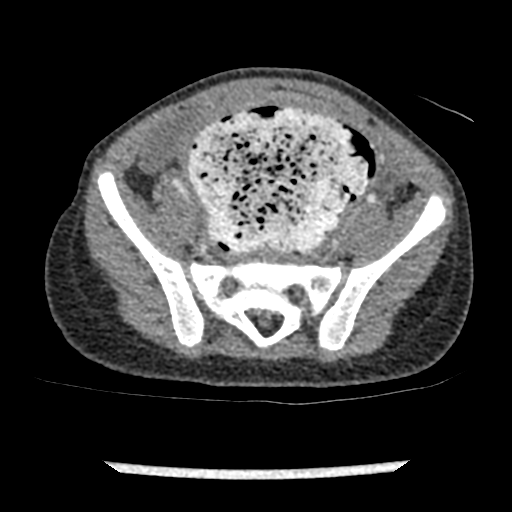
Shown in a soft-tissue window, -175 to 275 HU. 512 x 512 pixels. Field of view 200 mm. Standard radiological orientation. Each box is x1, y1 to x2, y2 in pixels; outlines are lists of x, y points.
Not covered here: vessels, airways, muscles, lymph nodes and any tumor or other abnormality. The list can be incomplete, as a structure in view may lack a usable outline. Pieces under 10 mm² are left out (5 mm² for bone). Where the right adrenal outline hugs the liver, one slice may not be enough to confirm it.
Pediatric CT, axial slice, female, 4 years old, with intravenous contrast.
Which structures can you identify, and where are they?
Bladder at outline [257, 89, 284, 89, 301, 92, 326, 100, 335, 107, 278, 97, 239, 101, 218, 109, 197, 122, 187, 132, 170, 159, 158, 170, 146, 173, 139, 168, 138, 157, 142, 145, 152, 129, 160, 122, 187, 108, 239, 92]. Rectum: outline [257, 100, 300, 102, 339, 114, 358, 125, 376, 150, 378, 170, 372, 185, 346, 214, 325, 246, 311, 256, 291, 258, 261, 252, 225, 260, 208, 247, 203, 215, 183, 169, 184, 143, 189, 133, 206, 118, 232, 106]. Small bowel at x1=391 y1=176 x2=405 y2=200. Bone: outline [104, 172, 110, 172, 113, 176, 127, 212, 144, 237, 162, 254, 181, 266, 203, 319, 202, 334, 197, 343, 187, 346, 178, 339, 169, 304, 157, 275, 104, 202, 97, 181, 100, 174]; outline [253, 262, 339, 267, 341, 277, 324, 306, 315, 314, 308, 293, 301, 284, 292, 283, 283, 288, 280, 293, 301, 311, 299, 326, 264, 347, 257, 345, 208, 306, 189, 268, 195, 263, 230, 269] with a hole [226, 275, 233, 275, 245, 287, 232, 297, 220, 300, 216, 294, 219, 282] with a hole [250, 307, 280, 312, 284, 316, 282, 326, 272, 336, 262, 337, 243, 312]; outline [432, 195, 438, 196, 442, 201, 445, 209, 443, 221, 399, 256, 373, 283, 360, 304, 343, 345, 336, 350, 322, 347, 319, 340, 320, 323, 338, 299, 352, 269, 370, 264, 394, 248, 412, 229]. The body surface (skin) is at outline [247, 67, 309, 69, 356, 86, 435, 150, 456, 175, 466, 198, 471, 226, 471, 298, 456, 339, 428, 368, 392, 381, 332, 389, 214, 387, 148, 380, 118, 373, 86, 358, 61, 333, 46, 295, 46, 254, 54, 228, 74, 193, 91, 151, 110, 132, 164, 96, 213, 74].